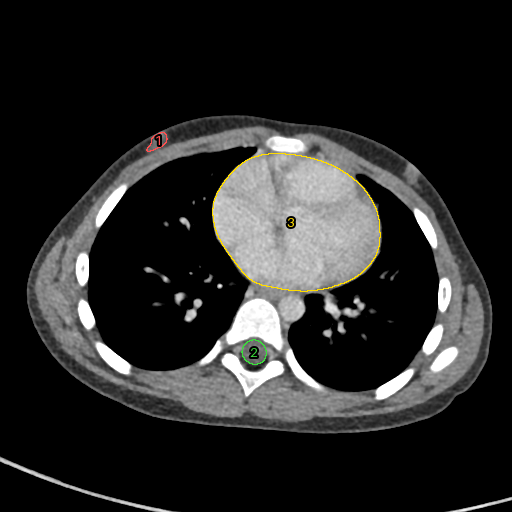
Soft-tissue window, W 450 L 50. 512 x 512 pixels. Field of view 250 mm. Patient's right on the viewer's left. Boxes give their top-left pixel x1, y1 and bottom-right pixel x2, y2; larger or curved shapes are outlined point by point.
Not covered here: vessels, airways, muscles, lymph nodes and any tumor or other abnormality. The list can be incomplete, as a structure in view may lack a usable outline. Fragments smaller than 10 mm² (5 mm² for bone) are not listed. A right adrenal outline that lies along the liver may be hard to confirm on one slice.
Axial CT image, female aged 5, with contrast.
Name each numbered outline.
1: right nipple area
2: vertebral canal
3: heart
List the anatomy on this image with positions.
- Vertebral canal: outline [252, 339, 260, 341, 264, 345, 266, 350, 264, 360, 257, 364, 252, 364, 246, 361, 242, 356, 241, 352, 243, 345, 247, 341]
- Right lung: outline [235, 148, 250, 148, 253, 152, 236, 163, 215, 189, 211, 198, 211, 227, 235, 272, 225, 285, 230, 288, 243, 286, 241, 300, 227, 328, 198, 359, 171, 369, 135, 365, 104, 340, 90, 306, 90, 253, 98, 233, 124, 195, 151, 172, 181, 158] with a hole [180, 215, 194, 224, 189, 231, 177, 220] with a hole [143, 265, 162, 271, 172, 283, 165, 284, 154, 274, 146, 274, 141, 269] with a hole [181, 289, 191, 291, 204, 300, 197, 318, 189, 327, 181, 318, 190, 300, 185, 300, 180, 308, 171, 303, 171, 294] with a hole [156, 299, 163, 299, 167, 304, 151, 308, 148, 304]
- Left lung: outline [365, 179, 390, 192, 413, 215, 433, 257, 437, 305, 423, 342, 396, 375, 368, 389, 339, 389, 319, 381, 300, 364, 288, 334, 292, 326, 305, 316, 308, 311, 306, 301, 311, 296, 321, 301, 323, 314, 330, 320, 321, 331, 329, 346, 334, 344, 335, 334, 344, 336, 348, 332, 346, 324, 349, 320, 379, 320, 376, 317, 378, 311, 359, 292, 351, 296, 349, 304, 340, 298, 342, 289, 347, 290, 369, 272, 384, 243, 386, 227, 380, 202, 364, 184] with a hole [388, 267, 394, 271, 398, 267, 400, 272, 392, 282, 379, 280, 377, 276]
- Heart: outline [268, 153, 295, 154, 321, 160, 347, 173, 364, 188, 377, 211, 380, 237, 375, 257, 360, 274, 332, 287, 300, 291, 261, 285, 249, 279, 237, 266, 216, 233, 213, 201, 224, 180, 238, 165, 251, 157]
- Esophagus: x1=259 y1=288 x2=284 y2=299
- Right nipple area: x1=146 y1=132 x2=167 y2=151
- Left nipple area: x1=404 y1=163 x2=419 y2=187
- Bone: x1=75 y1=253 x2=88 y2=285; x1=78 y1=300 x2=94 y2=328; outline [122, 185, 125, 185, 125, 190, 122, 195, 102, 223, 97, 226, 96, 216, 99, 210, 108, 197]; outline [98, 342, 105, 345, 129, 365, 128, 373, 122, 373, 106, 362, 100, 355, 96, 347, 96, 343]; x1=201 y1=341 x2=220 y2=363; outline [228, 353, 234, 355, 238, 359, 241, 366, 248, 372, 259, 372, 269, 362, 273, 360, 280, 362, 282, 364, 283, 370, 281, 373, 261, 383, 254, 388, 248, 395, 246, 395, 236, 375, 222, 363, 223, 357]; outline [256, 298, 268, 302, 277, 313, 282, 340, 280, 349, 277, 349, 271, 343, 258, 336, 250, 336, 234, 343, 228, 343, 226, 339, 226, 335, 232, 328, 241, 307, 245, 303]; outline [275, 136, 300, 140, 303, 143, 304, 148, 296, 152, 277, 151, 271, 147, 273, 143, 272, 142, 270, 142, 269, 144, 267, 142, 269, 139]; outline [288, 350, 291, 350, 293, 357, 302, 370, 319, 385, 319, 389, 309, 385, 294, 373, 286, 358, 286, 353]; outline [409, 369, 411, 369, 413, 372, 410, 378, 399, 389, 387, 397, 381, 399, 378, 399, 376, 397, 376, 391, 379, 387]; x1=414 y1=209 x2=437 y2=247; x1=423 y1=325 x2=442 y2=354; x1=431 y1=347 x2=457 y2=371; x1=438 y1=278 x2=451 y2=311
- Body surface (skin): outline [217, 115, 249, 115, 353, 132, 393, 150, 430, 182, 477, 265, 491, 303, 491, 337, 483, 367, 474, 381, 445, 408, 407, 425, 352, 433, 303, 433, 188, 423, 142, 413, 100, 394, 68, 372, 51, 354, 34, 326, 27, 302, 30, 270, 51, 231, 104, 171, 133, 146, 175, 124]